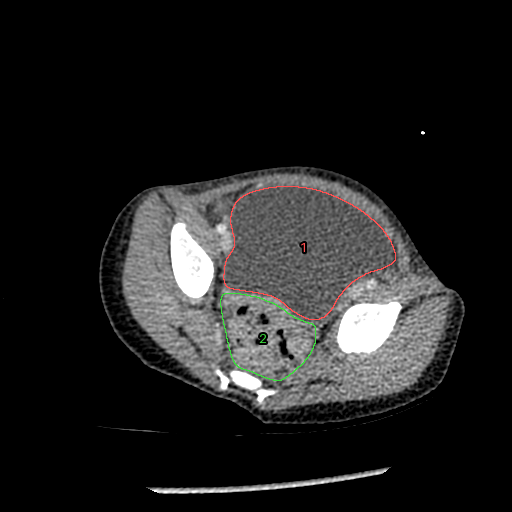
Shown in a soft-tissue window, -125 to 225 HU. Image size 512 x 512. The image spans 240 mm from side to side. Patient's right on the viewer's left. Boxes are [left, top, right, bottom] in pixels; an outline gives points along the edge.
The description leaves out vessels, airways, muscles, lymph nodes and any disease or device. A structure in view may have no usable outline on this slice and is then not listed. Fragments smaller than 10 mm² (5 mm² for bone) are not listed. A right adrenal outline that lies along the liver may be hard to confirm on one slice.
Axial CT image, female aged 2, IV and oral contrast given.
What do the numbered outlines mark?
1: urinary bladder
2: rectum
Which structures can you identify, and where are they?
Urinary bladder: outline 276,186 320,190 357,207 386,233 394,249 395,260 353,281 331,310 319,319 305,318 270,295 227,287 223,274 226,258 234,246 230,224 232,208 243,195; about 34.8 cm² on this slice
Rectum: outline 224,293 262,298 294,317 312,323 315,326 315,343 304,362 281,380 269,379 238,367 231,357 222,319 220,299; about 13.1 cm² on this slice
Skeleton: [171, 223, 213, 298]; [216, 370, 228, 389]; [231, 371, 260, 389]; [257, 389, 273, 401]; [337, 301, 401, 353]
Outer skin contour: outline 279,166 323,168 369,188 392,210 426,262 459,297 463,318 451,361 443,379 426,395 396,409 349,421 315,425 266,423 229,401 148,366 126,347 114,331 102,303 99,267 106,238 125,205 139,193 156,186